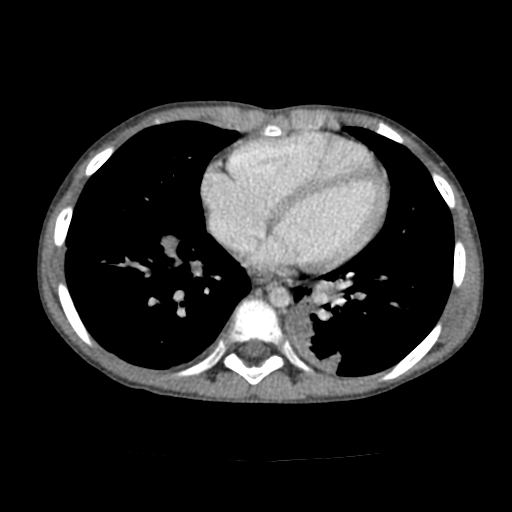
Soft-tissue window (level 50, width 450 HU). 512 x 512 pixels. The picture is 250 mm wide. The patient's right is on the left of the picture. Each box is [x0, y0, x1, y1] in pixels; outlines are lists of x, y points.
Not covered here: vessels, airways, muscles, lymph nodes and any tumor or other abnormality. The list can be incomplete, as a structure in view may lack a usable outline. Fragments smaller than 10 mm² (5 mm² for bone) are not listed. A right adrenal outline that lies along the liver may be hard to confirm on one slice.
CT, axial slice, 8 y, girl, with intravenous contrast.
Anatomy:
The right lung is at outline 173,122 200,122 237,134 207,162 199,182 199,200 205,232 243,269 249,280 249,290 235,304 215,338 196,355 168,367 146,367 108,350 85,325 66,280 66,238 78,199 92,176 139,132 with a hole 161,232 174,233 182,239 178,254 184,263 172,270 166,267 168,259 159,245 with a hole 125,255 151,267 153,275 144,278 133,268 117,268 99,262 104,258 109,262 121,261 with a hole 196,258 211,263 204,267 203,278 192,279 187,261 with a hole 175,289 186,292 184,304 187,315 184,318 175,314 175,303 171,299 with a hole 151,295 162,303 149,308 145,302; 70.6 cm². Heart at outline 296,131 329,133 357,142 376,159 386,184 382,216 367,240 341,263 306,277 235,260 209,232 201,201 204,175 225,150 249,138; 51.1 cm². Spinal canal: [241, 340, 265, 356]. The esophagus is at [252, 271, 271, 288]. The left lung is at [294, 287, 305, 298]; outline 349,127 363,128 404,146 427,170 447,206 453,226 451,286 437,320 398,361 364,375 340,375 338,367 342,354 338,349 324,357 319,357 312,349 315,319 326,322 334,316 334,310 340,313 347,302 356,300 363,303 366,299 368,295 364,291 349,291 356,275 353,270 342,272 333,279 326,276 347,264 374,239 384,226 390,205 392,184 388,170 372,149 347,131; 43.1 cm². Bones at outline 67,208 71,210 69,224 62,242 60,244 57,244 54,240 55,223 60,213; outline 60,286 63,286 66,289 71,299 73,307 89,340 88,343 77,334 65,314 59,297 58,289; [86, 148, 111, 174]; outline 220,342 223,343 224,351 219,359 213,365 196,373 184,373 188,369 208,358 219,346; outline 230,354 233,354 247,368 261,367 268,359 273,356 281,358 282,364 265,375 257,383 252,384 242,375 225,364 224,361 226,357; outline 250,300 260,300 272,308 281,334 276,342 272,340 266,341 257,337 251,337 243,340 238,339 235,341 232,340 231,336 233,334 240,334 242,332 235,328 236,314 244,302; [264, 126, 280, 134]; outline 286,342 294,355 305,365 306,369 297,365 286,354 284,349 284,345; [377, 123, 402, 141]; outline 436,327 439,327 439,334 431,347 421,358 411,367 394,378 385,379 385,376 391,373 398,364 420,344; [434, 175, 454, 206]; [454, 243, 465, 285]. The skin surface is at outline 208,100 273,108 304,104 354,108 395,122 430,148 461,187 481,246 481,309 464,344 437,366 384,392 353,400 304,404 227,403 163,395 120,383 80,356 55,329 40,299 37,252 48,208 77,161 105,134 152,108.